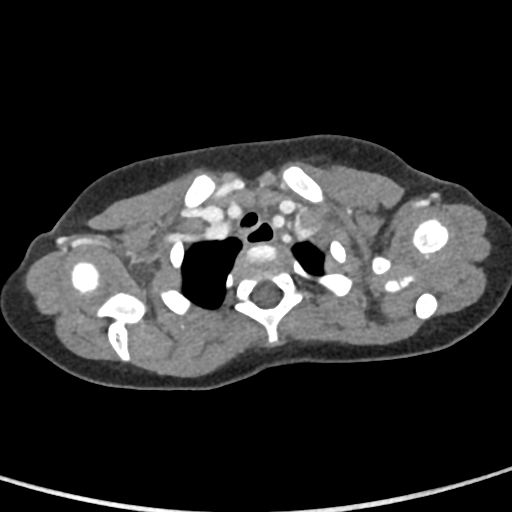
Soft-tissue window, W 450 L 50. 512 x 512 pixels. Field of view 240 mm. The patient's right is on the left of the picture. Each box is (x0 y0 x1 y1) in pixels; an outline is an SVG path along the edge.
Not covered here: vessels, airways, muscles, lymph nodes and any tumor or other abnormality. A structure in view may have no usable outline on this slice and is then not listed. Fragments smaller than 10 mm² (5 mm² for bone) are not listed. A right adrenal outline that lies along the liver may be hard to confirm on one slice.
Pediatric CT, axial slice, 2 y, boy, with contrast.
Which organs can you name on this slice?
Right lung, esophagus, vertebral canal and left lung.
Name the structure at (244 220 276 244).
Esophagus.
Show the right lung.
Outline M228 238H236L241 246L225 279L223 299L217 307H204L189 299L182 290L184 256L196 243L222 241Z.
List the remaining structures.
- Vertebral canal: (251 282 281 308)
- Left lung: (294 242 323 274)
- Bone: (72 262 98 292); outline M119 293L134 297L141 302L144 307L142 316L136 322H126L124 324L127 332V350L129 355V358L126 360L121 358L117 353L110 343L108 337V329L116 321V319L107 315H98V310L111 297Z; (161 290 189 314); (170 243 183 267); (185 175 215 206); outline M281 273H286L291 278L294 291L301 295V299L279 320L275 328L277 338L274 341H270L268 331L262 323L235 308L237 304L244 301L238 297L237 289L243 280H255L256 283L248 294L247 299L261 309H272L279 304L285 294L272 279L274 276Z; (248 246 274 259); outline M292 166L298 167L318 185L321 190L322 196L320 201L314 202L305 198L294 191L286 183L283 178V173Z; (294 262 305 276); (320 274 351 296); (330 241 345 262); (372 258 390 274); (385 276 412 291); (413 219 448 254); (416 293 436 318)
- Body surface (skin): outline M312 134L350 136L382 146L415 168L468 190L509 218L510 297L472 333L436 351L383 361L281 365L234 383L193 391L126 389L87 381L49 361L1 321V280L18 264L28 247L105 174L174 152Z